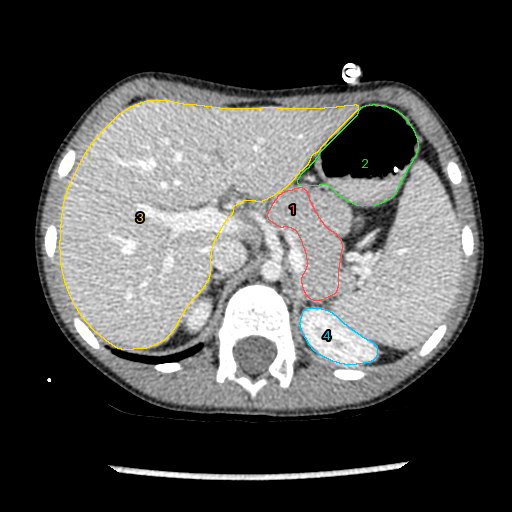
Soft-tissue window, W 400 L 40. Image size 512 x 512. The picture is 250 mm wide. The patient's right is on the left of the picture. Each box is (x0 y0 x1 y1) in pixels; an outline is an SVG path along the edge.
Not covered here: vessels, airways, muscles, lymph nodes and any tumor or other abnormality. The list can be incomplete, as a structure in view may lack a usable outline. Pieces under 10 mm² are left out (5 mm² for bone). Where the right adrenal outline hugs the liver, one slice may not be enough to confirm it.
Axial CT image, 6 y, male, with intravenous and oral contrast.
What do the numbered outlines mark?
1: pancreas
2: stomach
3: liver
4: left kidney
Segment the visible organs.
Liver: outline M147 100L220 108H323L356 104L358 109L311 156L308 164L285 188L262 201L244 200L233 207L232 214L213 243L209 278L172 332L149 347L121 349L90 327L68 293L60 264L61 214L70 181L93 140L119 113Z; about 98.4 cm² on this slice
Right lung: outline M189 350L192 351L189 354L180 357L177 360L149 362L141 359L143 357L164 359L166 357L184 353Z
Right kidney: (185 296 212 333); about 1.6 cm² on this slice
Spinal canal: (236 336 274 371)
Pancreas: outline M298 187L306 190L320 219L339 236L342 243L337 290L321 300L310 299L303 290L301 277L307 260L297 232L290 227H280L267 217L268 210L279 194Z; about 10.1 cm² on this slice
Stomach: outline M369 104L387 106L401 113L417 137L416 155L396 193L378 204L356 205L326 184L299 185L298 177L319 152L360 107Z; about 18.3 cm² on this slice
Left kidney: outline M312 307L332 312L353 330L373 342L377 346L376 357L368 362L344 364L332 361L314 351L304 337L299 324L302 311Z; about 6.8 cm² on this slice
Spleen: outline M420 163L437 176L455 214L459 234L458 269L453 295L445 311L413 345L398 350L356 330L336 312L334 305L340 294L358 289L369 279L386 247L408 177Z; about 30.6 cm² on this slice
Skeleton: (45 226 56 256); (58 150 74 176); (74 318 98 348); (156 363 180 372); outline M253 285L271 288L281 296L286 306L295 356L291 364V379L286 387H282L280 381L269 371L277 355L276 343L265 336L255 334L238 338L232 346L236 364L233 377H226L222 382L216 379L220 366L218 333L226 308L236 292Z; (237 377 265 395); (338 371 359 379); (420 325 445 355); (447 162 461 184); (461 226 473 254)
Outer skin contour: outline M149 71L263 89L311 86L338 80L348 83L386 80L409 86L429 102L452 133L467 162L477 193L483 231V263L473 307L456 340L432 367L382 402L331 415L200 414L172 411L140 399L103 374L76 350L56 323L38 274L35 225L42 185L57 149L86 109L117 82Z